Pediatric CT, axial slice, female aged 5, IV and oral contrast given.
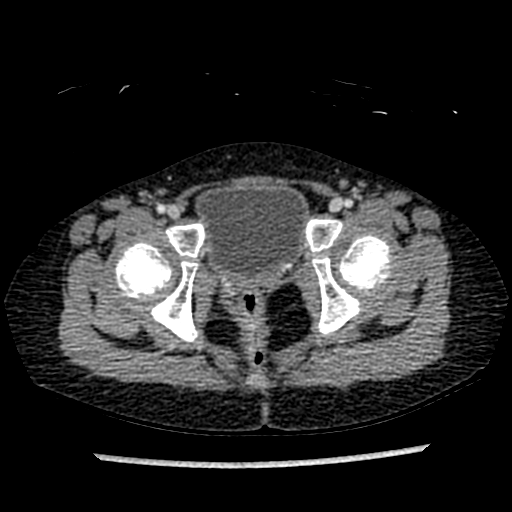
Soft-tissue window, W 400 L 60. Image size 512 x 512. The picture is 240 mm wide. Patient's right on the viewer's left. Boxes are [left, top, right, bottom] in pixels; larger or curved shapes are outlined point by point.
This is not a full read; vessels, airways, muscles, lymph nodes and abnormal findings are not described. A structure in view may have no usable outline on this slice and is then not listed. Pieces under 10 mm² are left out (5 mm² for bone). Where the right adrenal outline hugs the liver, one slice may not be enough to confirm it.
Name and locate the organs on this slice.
Head of the right femur: [117, 244, 169, 298]
Bladder: outline 227,185 286,187 305,200 307,215 303,240 288,261 268,273 247,279 228,275 215,265 208,251 197,201 203,191
Rectum: [233, 290, 266, 367]
Head of the left femur: [340, 236, 393, 289]
Remaining bones: outline 183,261 197,264 191,283 192,290 190,295 191,317 194,328 197,331 197,334 192,341 187,341 178,336 156,320 151,313 152,308 172,294 180,284 183,272 181,263; [166, 223, 204, 257]; [306, 219, 342, 251]; outline 326,257 329,259 330,272 334,281 345,290 347,294 359,302 357,306 359,311 337,329 324,334 318,327 322,311 322,298 318,275 312,260 320,260
Body surface (skin): outline 252,141 302,146 370,170 411,188 464,222 487,250 508,294 497,338 483,366 455,387 394,415 311,433 269,429 243,432 175,429 109,413 41,386 30,374 19,351 5,307 5,294 17,268 47,230 68,214 122,184 209,148